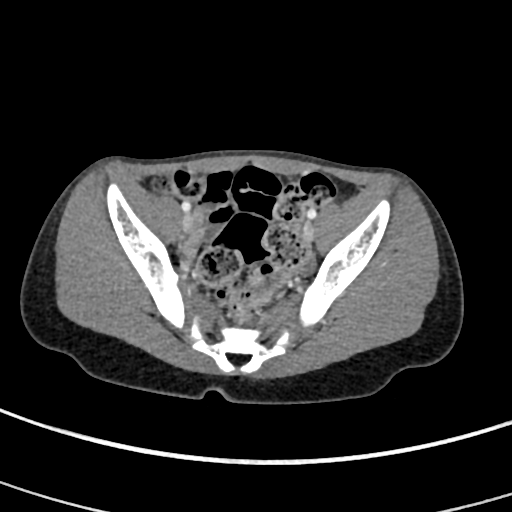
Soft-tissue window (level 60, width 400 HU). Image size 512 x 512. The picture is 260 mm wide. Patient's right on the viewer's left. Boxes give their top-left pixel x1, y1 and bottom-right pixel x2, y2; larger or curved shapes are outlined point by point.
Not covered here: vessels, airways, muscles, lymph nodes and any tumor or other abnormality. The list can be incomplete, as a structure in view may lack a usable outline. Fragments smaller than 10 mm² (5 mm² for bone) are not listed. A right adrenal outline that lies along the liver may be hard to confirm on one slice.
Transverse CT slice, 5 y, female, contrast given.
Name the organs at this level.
Small intestine, large intestine and rectum.
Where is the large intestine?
At x1=150 y1=168 x2=205 y2=200; outline [314, 171, 329, 177, 338, 191, 332, 202, 318, 209, 310, 206, 305, 213, 302, 232, 313, 247, 307, 263, 277, 290, 267, 305, 260, 302, 253, 289, 241, 286, 229, 293, 224, 307, 219, 306, 215, 291, 202, 285, 196, 277, 194, 267, 199, 256, 239, 212, 271, 221, 285, 185].
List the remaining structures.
Small intestine: outline [245, 164, 255, 164, 265, 168, 283, 181, 281, 191, 271, 209, 271, 218, 251, 211, 236, 211, 206, 242, 206, 226, 194, 207, 206, 192, 205, 175, 208, 172]
Rectum: x1=228 y1=288 x2=258 y2=324
Bones: outline [112, 184, 118, 188, 134, 214, 163, 244, 167, 252, 171, 266, 178, 277, 176, 285, 184, 314, 181, 327, 173, 324, 160, 312, 118, 239, 107, 204, 107, 193]; outline [194, 323, 197, 326, 201, 338, 208, 346, 219, 344, 225, 339, 222, 332, 225, 328, 257, 331, 258, 334, 254, 341, 266, 350, 271, 350, 285, 332, 287, 332, 288, 337, 286, 343, 282, 345, 284, 349, 283, 353, 264, 360, 257, 369, 251, 372, 246, 372, 241, 369, 252, 358, 253, 355, 251, 353, 227, 351, 225, 353, 226, 359, 232, 365, 233, 369, 224, 371, 210, 355, 193, 347, 197, 341, 191, 334]; outline [383, 200, 389, 205, 388, 220, 368, 262, 332, 301, 324, 314, 314, 323, 305, 325, 300, 315, 304, 295, 313, 283, 325, 257]
Skin surface: outline [218, 150, 296, 152, 333, 162, 390, 168, 412, 179, 440, 215, 459, 263, 464, 308, 461, 328, 451, 349, 434, 363, 404, 371, 366, 397, 300, 405, 251, 405, 216, 396, 172, 397, 107, 383, 36, 341, 22, 319, 21, 284, 40, 228, 67, 185, 85, 168, 103, 158, 172, 158]